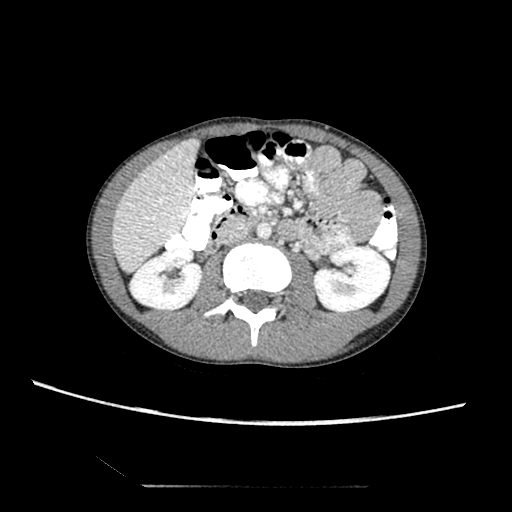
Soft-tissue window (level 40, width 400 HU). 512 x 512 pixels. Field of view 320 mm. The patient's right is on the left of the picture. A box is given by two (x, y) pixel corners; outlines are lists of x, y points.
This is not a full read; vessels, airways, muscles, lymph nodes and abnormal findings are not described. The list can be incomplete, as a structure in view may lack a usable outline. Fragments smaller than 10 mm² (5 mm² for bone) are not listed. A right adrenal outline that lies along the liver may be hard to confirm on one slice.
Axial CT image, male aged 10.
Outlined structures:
Liver: outline (190, 139) (194, 139) (197, 146) (192, 168) (192, 197) (183, 225) (133, 270) (127, 271) (120, 264) (112, 241) (116, 206) (142, 171) (174, 146); about 26.1 cm² on this slice
Duodenum: outline (237, 203) (248, 208) (255, 219) (245, 220) (240, 217) (233, 217) (226, 221) (220, 230) (215, 249) (212, 252) (206, 252) (205, 248) (213, 222) (227, 209); about 3.0 cm² on this slice
Small intestine: outline (295, 139) (307, 141) (313, 149) (333, 146) (343, 161) (357, 158) (365, 165) (365, 181) (379, 196) (381, 212) (375, 229) (364, 241) (340, 246) (319, 259) (313, 259) (299, 241) (286, 240) (278, 233) (277, 228) (285, 218) (299, 216) (308, 207) (299, 173) (293, 176) (281, 204) (245, 204) (236, 198) (237, 184) (260, 173) (262, 149) (273, 141) (281, 150); about 39.7 cm² on this slice
Large intestine: outline (259, 129) (285, 131) (293, 138) (282, 148) (269, 139) (257, 152) (257, 172) (252, 176) (243, 177) (237, 182) (225, 170) (222, 172) (223, 184) (233, 202) (211, 221) (207, 239) (201, 249) (186, 246) (162, 249) (186, 224) (195, 194) (195, 161) (205, 154) (202, 144) (204, 140) (211, 136) (240, 134); outline (385, 194) (388, 194) (392, 200) (397, 223) (397, 250) (394, 261) (390, 260) (379, 250) (371, 245) (368, 245) (367, 243) (382, 221) (384, 213) (383, 197); about 25.5 cm² on this slice
Right kidney: outline (179, 247) (189, 248) (194, 254) (191, 261) (201, 269) (201, 278) (195, 294) (183, 306) (176, 309) (159, 309) (139, 302) (130, 291) (130, 281) (135, 272) (145, 263) (167, 250); about 13.0 cm² on this slice
Left kidney: outline (353, 245) (366, 246) (381, 254) (390, 267) (389, 280) (376, 299) (359, 309) (349, 311) (329, 309) (322, 305) (316, 293) (315, 273) (321, 268) (332, 268) (350, 276) (354, 272) (354, 266) (351, 263) (340, 266) (329, 258) (335, 251); about 14.4 cm² on this slice
Skeleton: outline (230, 298) (236, 304) (244, 306) (254, 314) (256, 314) (264, 308) (275, 309) (275, 317) (272, 320) (264, 322) (260, 326) (258, 330) (256, 344) (254, 346) (251, 342) (251, 331) (249, 324) (245, 320) (236, 317) (230, 309) (228, 309) (224, 313) (213, 313) (205, 315) (207, 312) (213, 310); outline (246, 243) (271, 246) (284, 255) (290, 267) (291, 278) (283, 288) (274, 292) (249, 287) (233, 292) (224, 283) (223, 267) (226, 256) (233, 248)
Outer skin contour: outline (231, 116) (266, 121) (307, 119) (337, 128) (381, 155) (411, 190) (423, 218) (427, 241) (423, 277) (413, 302) (400, 321) (359, 353) (334, 363) (299, 369) (190, 361) (161, 349) (136, 332) (115, 312) (100, 291) (88, 260) (86, 229) (92, 204) (104, 182) (129, 156) (150, 142) (200, 122)